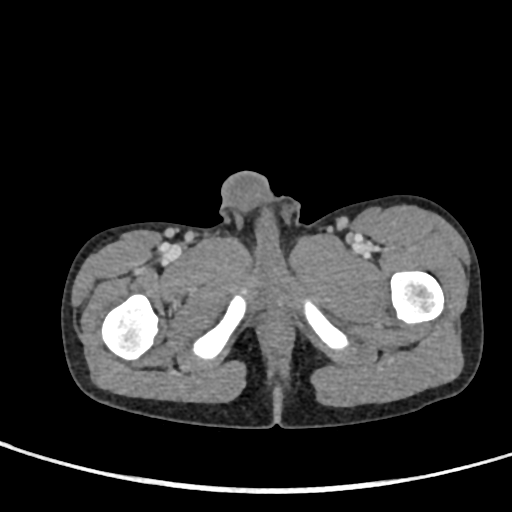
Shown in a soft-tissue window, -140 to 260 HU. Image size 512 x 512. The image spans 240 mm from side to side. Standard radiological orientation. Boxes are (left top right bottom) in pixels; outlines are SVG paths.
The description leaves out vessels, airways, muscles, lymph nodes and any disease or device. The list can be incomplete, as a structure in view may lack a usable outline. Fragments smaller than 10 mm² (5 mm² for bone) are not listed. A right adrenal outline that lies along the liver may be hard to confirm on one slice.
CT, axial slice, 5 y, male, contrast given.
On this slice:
Right proximal femur: outline M134 294L143 295L149 300L158 325L157 332L149 347L137 358L127 359L116 354L107 346L101 330L108 313Z; 5.9 cm². The left proximal femur is at (391 271 443 324); 5.2 cm². The other bones are at outline M237 296L242 298L244 301L245 309L243 315L229 335L221 350L216 355L210 358H203L196 354L194 351L195 343L222 320L230 303Z; outline M307 303H311L335 328L343 334L346 339V344L343 347H331L318 335L306 316L305 305Z. The skin surface is at outline M241 172L261 176L312 218L351 204L391 195L418 196L446 210L469 238L480 273L483 345L479 364L467 385L446 399L400 417L323 430L203 429L115 409L88 396L70 372L61 332L64 286L78 252L97 234L121 225L140 222L207 224L218 213L225 183Z.